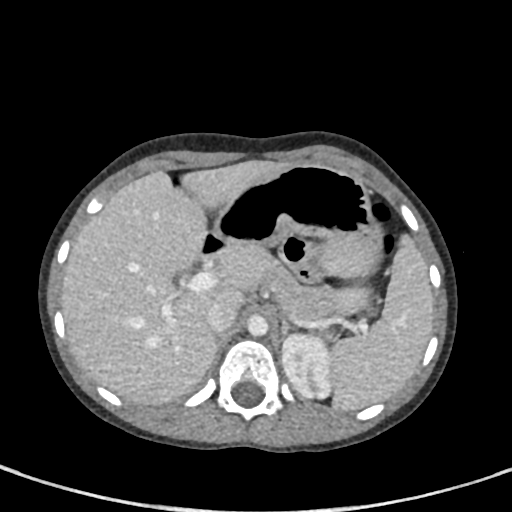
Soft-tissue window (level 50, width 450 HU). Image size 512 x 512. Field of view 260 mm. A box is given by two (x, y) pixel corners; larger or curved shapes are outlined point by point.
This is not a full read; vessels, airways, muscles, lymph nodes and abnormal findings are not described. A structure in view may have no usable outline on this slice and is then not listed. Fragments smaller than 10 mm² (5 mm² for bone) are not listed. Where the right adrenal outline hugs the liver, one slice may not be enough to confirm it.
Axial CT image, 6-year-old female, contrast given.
Structures:
[{"structure": "spinal canal", "location": ["(231, 381)-(264, 408)"]},
{"structure": "liver", "location": ["outline (247, 161) (274, 161) (287, 165) (267, 179) (243, 187) (225, 203) (205, 209) (207, 220) (198, 255) (203, 258) (212, 256) (229, 245) (258, 244) (268, 253) (264, 270) (237, 309) (219, 305) (211, 313) (209, 325) (220, 339) (209, 368) (194, 388) (181, 398) (164, 404) (139, 404) (117, 397) (81, 369) (68, 345) (62, 284) (72, 245) (90, 219) (116, 192) (152, 172) (165, 172) (172, 185) (178, 187) (184, 174)"]},
{"structure": "spleen", "location": ["outline (404, 234) (413, 240) (421, 253) (430, 282) (433, 315) (425, 353) (410, 379) (392, 395) (357, 409) (336, 410) (332, 407) (329, 354) (341, 340) (365, 335) (381, 319) (394, 257)"]},
{"structure": "stomach", "location": ["outline (306, 163) (331, 166) (359, 179) (368, 194) (371, 212) (381, 227) (382, 259) (370, 277) (371, 301) (354, 315) (341, 316) (337, 313) (336, 295) (340, 281) (317, 270) (312, 264) (323, 241) (320, 237) (291, 232) (278, 245) (267, 247) (256, 242) (229, 243) (214, 231) (219, 214) (242, 190) (287, 168)"]},
{"structure": "pancreas", "location": ["outline (270, 256) (279, 260) (295, 281) (302, 286) (331, 286) (335, 291) (333, 314) (318, 319) (299, 319) (287, 315) (277, 304) (271, 289) (258, 281) (268, 265)"]},
{"structure": "duodenum", "location": ["(199, 230)-(227, 256)"]},
{"structure": "small intestine", "location": ["outline (289, 234) (321, 239) (321, 242) (310, 263) (316, 271) (329, 277) (325, 282) (316, 285) (304, 285) (300, 283) (278, 256) (276, 249)"]},
{"structure": "large intestine", "location": ["(168, 171)-(180, 186)", "(372, 199)-(393, 224)", "(384, 231)-(395, 257)"]},
{"structure": "left kidney", "location": ["outline (294, 333) (307, 333) (317, 336) (327, 347) (331, 391) (324, 399) (310, 398) (303, 395) (292, 385) (284, 372) (282, 345) (286, 337)"]},
{"structure": "bones", "location": ["(54, 312)-(64, 337)", "(57, 241)-(69, 262)", "(87, 199)-(102, 213)", "(98, 387)-(120, 405)", "(186, 379)-(215, 406)", "outline (245, 341) (258, 343) (269, 352) (278, 380) (276, 395) (281, 404) (271, 414) (258, 413) (248, 419) (239, 412) (227, 411) (218, 401) (220, 395) (220, 368) (228, 352) (235, 345) with a hole (252, 377) (264, 386) (266, 395) (260, 404) (246, 409) (232, 399) (230, 387) (238, 380) (246, 380)", "(282, 384)-(292, 400)", "(357, 404)-(383, 419)", "(402, 206)-(417, 230)", "(423, 337)-(437, 364)", "(429, 265)-(440, 286)"]},
{"structure": "skin surface", "location": ["outline (307, 131) (347, 136) (377, 153) (420, 199) (441, 232) (453, 265) (457, 316) (449, 357) (426, 398) (407, 417) (382, 433) (354, 445) (320, 452) (176, 447) (136, 437) (94, 414) (70, 390) (56, 368) (44, 338) (38, 305) (38, 282) (44, 251) (70, 202) (114, 159) (148, 140) (195, 132) (266, 137)"]}]